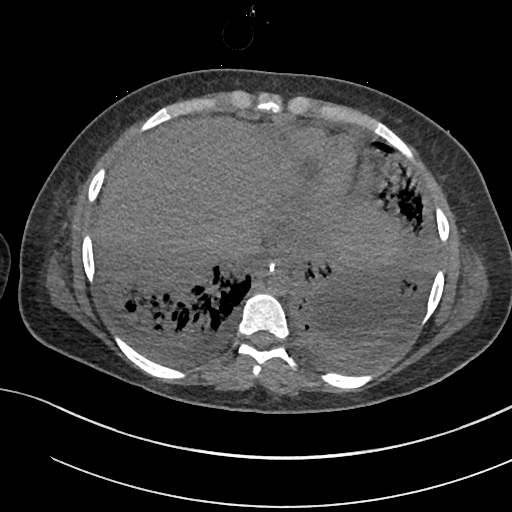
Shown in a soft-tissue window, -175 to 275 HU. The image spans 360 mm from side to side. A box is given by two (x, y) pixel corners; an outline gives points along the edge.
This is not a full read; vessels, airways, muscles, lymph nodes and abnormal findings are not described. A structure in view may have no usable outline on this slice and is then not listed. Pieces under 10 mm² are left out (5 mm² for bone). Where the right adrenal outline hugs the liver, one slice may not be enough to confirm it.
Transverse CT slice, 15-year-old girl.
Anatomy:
[{"structure": "liver", "location": ["outline (201, 116) (278, 126) (285, 135) (286, 157) (290, 161) (301, 162) (306, 169) (308, 197) (303, 211) (284, 225) (261, 251) (220, 258) (193, 281) (152, 284) (114, 277) (102, 266) (94, 242) (99, 201) (112, 168) (127, 149) (147, 134)", "outline (346, 198) (364, 202) (397, 221) (400, 228) (400, 248) (393, 263) (372, 268) (343, 265) (333, 259) (317, 241) (310, 226) (311, 214) (317, 210) (330, 209)"]},
{"structure": "right lung", "location": ["outline (245, 281) (249, 283) (249, 288) (245, 294) (240, 301) (231, 308) (231, 310) (227, 314) (219, 314) (219, 322) (214, 327) (212, 324) (212, 317) (210, 311) (212, 309) (218, 310) (220, 308) (220, 300) (222, 294) (224, 292) (227, 294) (230, 291) (232, 285) (240, 284)"]},
{"structure": "spinal canal", "location": ["(252, 330)-(274, 349)"]},
{"structure": "esophagus", "location": ["(264, 259)-(278, 273)"]},
{"structure": "heart", "location": ["outline (303, 120) (323, 122) (340, 128) (349, 133) (356, 142) (358, 161) (353, 184) (344, 197) (325, 209) (311, 207) (308, 167) (303, 160) (293, 159) (288, 155) (286, 129)"]},
{"structure": "left lung", "location": ["(401, 202)-(409, 214)"]},
{"structure": "bones", "location": ["(82, 237)-(94, 280)", "outline (101, 170) (103, 170) (104, 173) (103, 180) (96, 196) (91, 200) (88, 195) (89, 186) (93, 178)", "outline (117, 338) (146, 359) (161, 366) (175, 370) (183, 375) (181, 377) (165, 378) (158, 377) (147, 372) (133, 362) (123, 352) (118, 344) (116, 339)", "outline (206, 99) (213, 100) (213, 105) (209, 107) (205, 106) (197, 110) (195, 109) (193, 111) (187, 111) (185, 113) (179, 113) (151, 127) (145, 129) (142, 128) (150, 118) (163, 108) (188, 101) (190, 102) (192, 100)", "(231, 92)-(249, 108)", "(239, 294)-(287, 337)", "outline (243, 344) (252, 347) (259, 352) (268, 352) (273, 349) (282, 348) (287, 356) (292, 360) (294, 365) (290, 365) (286, 360) (279, 356) (271, 357) (262, 363) (259, 363) (254, 357) (248, 353) (241, 353) (239, 351) (240, 346)", "(253, 366)-(260, 374)", "(258, 94)-(281, 112)", "(290, 98)-(310, 113)", "outline (328, 106) (331, 108) (337, 106) (342, 109) (351, 110) (363, 116) (365, 115) (376, 120) (394, 134) (408, 148) (411, 155) (408, 156) (380, 134) (357, 123) (343, 120) (335, 121) (330, 118) (326, 118) (322, 115) (322, 110)", "(322, 373)-(369, 388)", "outline (439, 272) (441, 272) (443, 276) (443, 287) (441, 295) (433, 311) (424, 320) (428, 312) (428, 300) (430, 292) (434, 280)", "(436, 209)-(448, 240)"]},
{"structure": "skin surface", "location": ["outline (214, 68) (311, 74) (360, 84) (392, 96) (424, 114) (467, 151) (483, 177) (511, 246) (510, 317) (474, 359) (428, 387) (374, 405) (325, 413) (268, 415) (191, 405) (151, 393) (51, 349) (28, 330) (20, 314) (16, 283) (11, 281) (1, 292) (0, 289) (1, 238) (13, 249) (19, 246) (34, 201) (56, 163) (74, 139) (109, 106) (157, 80)"]}]